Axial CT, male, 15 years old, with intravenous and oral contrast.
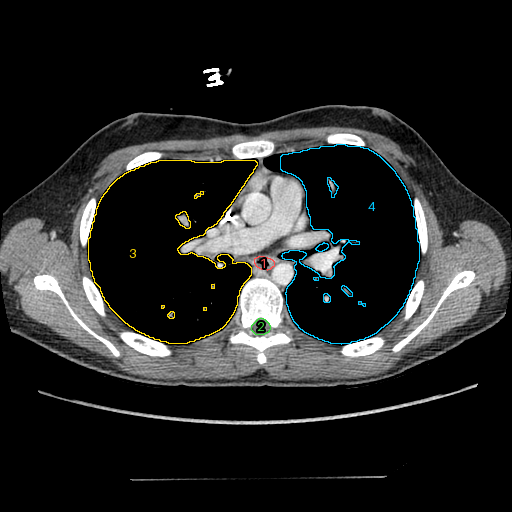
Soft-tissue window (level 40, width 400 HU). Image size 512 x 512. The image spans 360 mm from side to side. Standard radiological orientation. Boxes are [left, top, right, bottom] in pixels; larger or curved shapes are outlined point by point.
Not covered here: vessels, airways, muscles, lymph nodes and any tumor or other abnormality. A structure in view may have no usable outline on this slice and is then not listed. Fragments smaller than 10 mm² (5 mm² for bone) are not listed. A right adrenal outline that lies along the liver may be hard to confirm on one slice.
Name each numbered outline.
1: esophagus
2: spinal canal
3: right lung
4: left lung
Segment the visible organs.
The right lung is at outline 158,160 257,162 217,223 177,249 181,254 192,252 208,258 218,268 225,265 217,259 220,254 228,254 233,263 245,262 251,267 251,275 241,287 235,310 226,324 187,343 160,341 125,323 104,300 94,282 88,260 88,238 103,194 124,173 with a hole 183,211 190,222 188,228 175,217; 109.3 cm². Spinal canal at [251, 318, 270, 334]. The esophagus is at [254, 256, 274, 270]; 1.2 cm². Left lung: outline 336,144 368,148 395,171 411,200 419,242 415,277 397,314 376,333 341,344 318,339 293,321 285,292 296,273 296,262 281,256 289,250 303,251 306,255 299,261 326,278 334,274 333,266 345,257 341,250 348,240 333,243 332,234 327,229 312,228 302,182 280,169 282,154 with a hole 328,177 338,187 333,197 327,183 with a hole 343,285 352,293 351,296 341,288; [315, 242, 328, 251]; 96.4 cm². Bones: outline 37,275 50,275 53,277 58,283 67,304 76,316 95,334 111,343 118,351 119,355 114,355 102,341 83,328 71,314 63,300 55,292 51,290 38,289 34,283 34,278; outline 91,200 95,202 95,208 87,238 85,243 83,244 80,239 80,223 83,211; outline 84,278 87,278 95,286 100,295 103,307 102,315 93,307 87,298 83,287; outline 128,332 138,334 159,342 164,346 169,353 164,356 152,356 136,350 127,344 122,338 122,335; outline 146,152 156,152 159,154 159,157 130,169 127,168 127,165 134,158; outline 240,332 243,332 252,338 262,336 267,338 282,333 289,338 289,341 287,343 271,345 260,351 255,347 244,343 233,343 231,339; [233, 140, 273, 158]; [240, 278, 282, 327]; [257, 353, 265, 363]; [328, 134, 363, 145]; [342, 337, 382, 356]; outline 467,270 472,271 474,274 474,278 469,284 465,287 455,289 447,295 427,324 400,349 395,351 393,348 427,319 438,304 444,291 456,275 460,272; outline 420,281 423,283 422,296 413,313 407,318 406,304 408,298 416,284; outline 416,200 419,202 421,206 426,223 427,247 424,252 422,250 416,220 416,212 414,205. The skin surface is at outline 334,104 380,108 398,117 430,146 465,186 510,224 510,295 503,314 486,331 449,353 391,379 325,389 199,389 139,385 64,361 29,343 14,331 1,296 1,218 16,200 61,166 97,131 120,118 141,112 186,114 249,124.